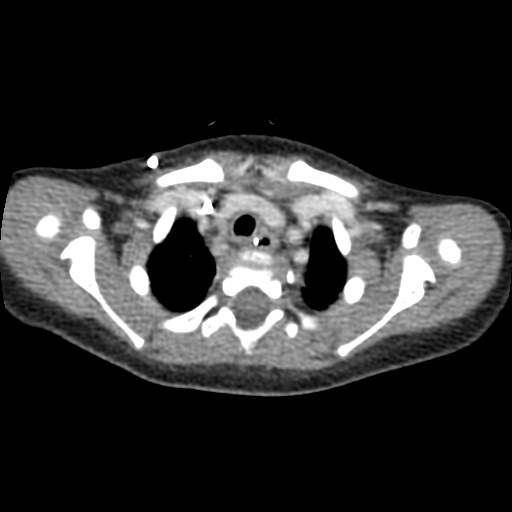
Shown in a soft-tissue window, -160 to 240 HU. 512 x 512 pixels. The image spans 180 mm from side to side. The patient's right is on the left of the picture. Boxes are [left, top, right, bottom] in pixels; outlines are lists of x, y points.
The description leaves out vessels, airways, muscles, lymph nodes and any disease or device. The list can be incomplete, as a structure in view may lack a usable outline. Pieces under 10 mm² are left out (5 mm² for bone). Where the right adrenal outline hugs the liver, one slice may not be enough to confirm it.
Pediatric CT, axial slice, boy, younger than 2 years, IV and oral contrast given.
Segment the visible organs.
| Label | Position |
|---|---|
| Spinal canal | [230, 286, 271, 329] |
| Right lung | outline 182,220 188,220 193,224 213,260 214,272 201,299 192,307 176,310 166,305 154,292 148,264 153,252 166,240 174,225 |
| Left lung | outline 320,225 326,226 330,230 337,249 346,261 347,271 345,282 337,298 325,309 316,310 310,308 304,302 301,289 304,285 312,234 316,227 |
| Esophagus | [249, 231, 277, 252] |
| Bones | [36, 215, 59, 237]; outline 81,236 89,236 95,243 94,279 99,293 109,308 143,340 140,347 135,345 128,334 111,317 101,303 91,293 75,282 70,275 72,261 69,257 62,258 61,254 73,240; [83, 209, 99, 229]; [129, 266, 148, 295]; [153, 206, 176, 241]; outline 206,159 214,161 221,168 223,173 223,179 221,181 190,181 170,184 166,186 161,186 157,182 157,180 160,177 170,172 193,166; [164, 297, 215, 332]; outline 223,307 226,307 231,311 235,319 235,326 242,331 256,330 262,326 267,316 273,310 280,310 282,312 282,316 253,341 250,346 246,349 242,345 240,338 234,332 231,326 227,323 221,325 207,336 205,336 202,333 202,324 209,318 215,316; [223, 266, 281, 298]; [243, 252, 269, 263]; outline 297,161 301,161 315,170 331,174 351,184 355,188 357,193 354,196 350,197 342,192 333,191 326,187 306,181 290,180 287,176 290,166; [332, 216, 350, 254]; outline 413,254 419,256 430,267 434,277 433,281 427,279 423,281 424,292 421,298 415,303 395,313 382,326 354,346 345,355 340,355 338,353 340,346 353,341 366,332 390,310 399,294 404,258; [344, 277, 364, 303]; [403, 224, 420, 248]; [439, 239, 460, 263] |
| Skin surface | outline 232,133 266,133 296,139 390,180 470,196 498,208 510,216 510,305 478,339 443,357 338,387 280,396 228,394 153,383 19,321 1,306 0,229 4,208 1,200 20,174 43,166 97,165 |